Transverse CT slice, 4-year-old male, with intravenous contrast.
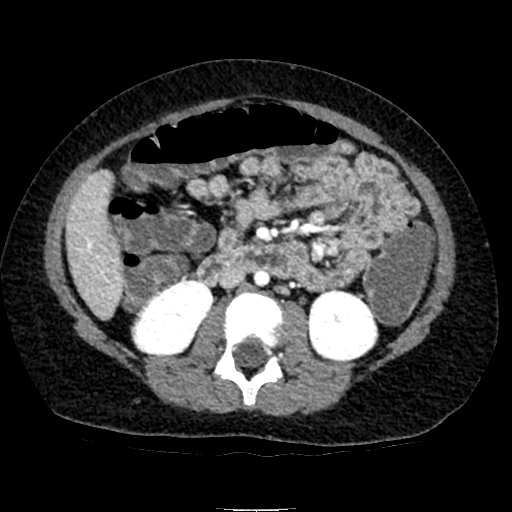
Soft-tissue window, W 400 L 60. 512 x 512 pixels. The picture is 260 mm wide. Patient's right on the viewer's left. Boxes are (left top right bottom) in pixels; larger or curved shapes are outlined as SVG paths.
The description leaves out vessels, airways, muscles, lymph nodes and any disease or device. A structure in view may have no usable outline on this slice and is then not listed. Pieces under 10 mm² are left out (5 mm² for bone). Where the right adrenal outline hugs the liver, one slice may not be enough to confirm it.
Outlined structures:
Liver: outline M98 170H107L113 176L106 214L122 270L121 291L107 319L99 318L81 296L66 251V221L72 200L83 181Z
Large intestine: outline M116 195L153 199L176 214L209 223L216 232L212 248L199 259L191 260L187 275L157 292L134 312H127L120 306L124 268L119 241L108 214L109 202Z; outline M268 101L286 104L333 123L339 131L334 152L321 159L293 163H283L268 153H251L212 173L185 177L174 189L149 183L144 193H135L120 177L119 170L132 146L159 124L231 106Z; outline M410 220L421 221L433 230V258L427 281L411 313L401 324L388 325L381 322L372 311L362 279L384 239Z
Right kidney: outline M184 281L201 282L208 288L212 297L211 305L191 341L182 351L169 355L140 350L135 345L131 333L136 316L155 296L173 284Z
Small intestine: (186 174 230 201); outline M342 139L349 140L359 151L369 152L391 163L420 203L417 214L388 233L379 246L369 252L367 264L354 281L339 288L310 290L290 274L292 253L288 243L291 241L305 244L313 266L335 269L339 265L343 255H329L323 239L337 240L340 237L350 213L348 208L338 217L323 223H315L308 218L312 208L282 213L271 219H257L246 229L237 247L220 250V231L235 223L232 200L236 196L247 198L258 183L256 175H245L239 170L244 159L271 156L284 167L318 162L334 154Z
Duodenum: outline M260 245L282 246L289 251L290 266L286 278H282L270 271H250L239 268L225 269L219 275L217 283L214 286L208 285L197 278L198 267L206 257Z
Left kidney: outline M328 291H343L355 296L371 313L377 329V337L371 348L364 354L351 359L333 360L320 355L312 345L309 335L310 309L314 301Z
Bones: outline M241 294L258 295L273 300L281 312L282 320L273 329L276 340L273 345H268L259 337L251 334L232 346L231 355L234 367L247 381L249 382L262 372L273 357L276 358L281 372V376L276 381L266 382L258 388L254 402L249 405L244 402L242 390L234 381L224 379L215 372L227 347L224 325L226 310L231 302Z
Skin surface: outline M228 58L300 64L372 90L416 120L444 150L467 185L481 216L493 258L498 301L497 334L489 358L467 398L429 431L405 439L340 447L297 445L251 437L129 435L89 427L62 417L49 405L32 378L1 300L0 254L1 241L35 174L58 143L82 119L113 96L176 68Z